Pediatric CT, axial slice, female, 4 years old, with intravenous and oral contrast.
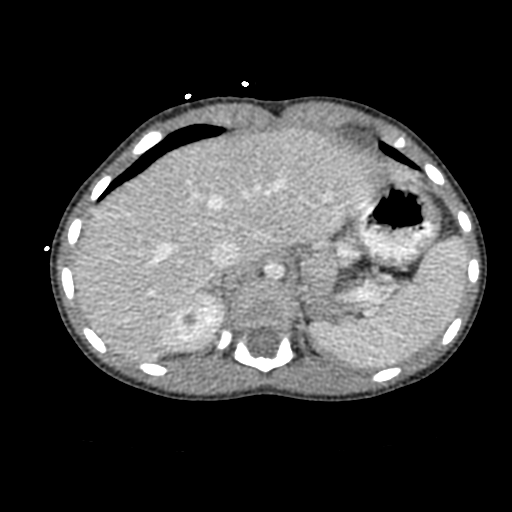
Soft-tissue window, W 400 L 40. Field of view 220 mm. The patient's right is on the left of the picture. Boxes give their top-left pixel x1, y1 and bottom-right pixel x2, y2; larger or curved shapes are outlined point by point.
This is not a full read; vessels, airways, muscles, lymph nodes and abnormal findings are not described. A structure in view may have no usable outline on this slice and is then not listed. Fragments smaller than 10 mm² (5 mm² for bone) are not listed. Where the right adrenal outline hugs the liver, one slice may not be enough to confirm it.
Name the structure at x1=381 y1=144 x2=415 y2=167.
Left lung.
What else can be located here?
Vertebral canal: x1=246 y1=327 x2=278 y2=356
Right lung: outline [198, 125, 214, 126, 220, 131, 216, 135, 200, 137, 172, 147, 156, 157, 140, 171, 127, 179, 124, 179, 116, 185, 112, 185, 118, 177, 121, 176, 149, 150, 164, 141, 171, 134, 189, 126]; area 2.4 cm²
Liver: outline [290, 127, 316, 131, 342, 145, 400, 166, 415, 177, 370, 195, 326, 239, 281, 247, 234, 271, 223, 270, 217, 274, 169, 312, 160, 334, 161, 355, 156, 360, 137, 361, 115, 352, 86, 318, 78, 301, 75, 282, 78, 244, 101, 202, 179, 148, 205, 140]; area 72.1 cm²
Spleen: outline [454, 236, 460, 238, 465, 247, 465, 282, 452, 318, 432, 341, 401, 361, 373, 368, 342, 361, 314, 341, 308, 329, 312, 322, 338, 324, 375, 307, 416, 278, 424, 255, 432, 247]; area 17.7 cm²
Stomach: outline [405, 183, 418, 184, 428, 192, 439, 213, 441, 226, 436, 239, 411, 264, 391, 269, 376, 265, 366, 258, 355, 236, 355, 216, 380, 194]; area 10.2 cm²
Pancreas: x1=307 y1=250 x2=337 y2=297; area 2.4 cm²
Small bowel: x1=335 y1=235 x2=360 y2=268; area 1.2 cm²
Right kidney: outline [200, 294, 214, 296, 223, 304, 224, 315, 220, 326, 206, 342, 195, 349, 185, 352, 167, 349, 164, 346, 163, 335, 170, 317, 184, 302]; area 4.7 cm²
Bone: x1=61 y1=268 x2=73 y2=298; x1=68 y1=219 x2=81 y2=244; x1=84 y1=328 x2=105 y2=352; x1=91 y1=176 x2=110 y2=199; x1=133 y1=132 x2=161 y2=154; x1=140 y1=363 x2=166 y2=375; x1=218 y1=331 x2=230 y2=348; outline [284, 338, 286, 338, 289, 343, 289, 347, 292, 353, 291, 358, 284, 364, 273, 367, 267, 371, 263, 371, 256, 367, 242, 363, 235, 357, 237, 345, 241, 342, 252, 357, 263, 357, 273, 359, 277, 355, 279, 346]; x1=373 y1=368 x2=399 y2=381; x1=396 y1=139 x2=403 y2=146; x1=425 y1=164 x2=443 y2=184; x1=442 y1=319 x2=460 y2=344; x1=458 y1=211 x2=470 y2=231; x1=468 y1=259 x2=478 y2=282
Body surface (skin): outline [237, 95, 266, 99, 327, 96, 364, 104, 412, 131, 454, 177, 481, 229, 486, 256, 485, 286, 479, 308, 464, 339, 432, 373, 398, 389, 362, 399, 318, 401, 257, 395, 211, 401, 185, 400, 144, 391, 112, 377, 95, 365, 73, 340, 54, 298, 50, 251, 58, 224, 75, 193, 114, 150, 149, 119, 189, 102]